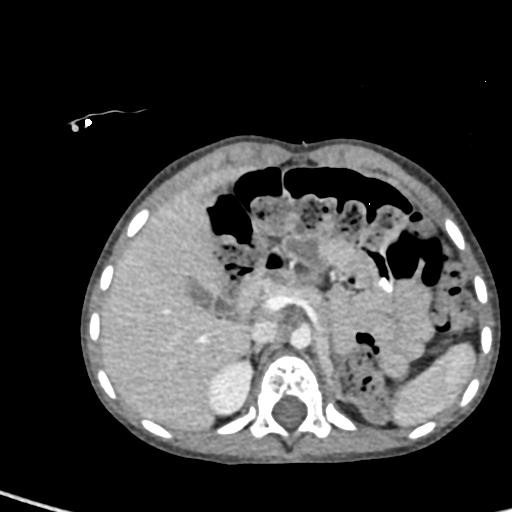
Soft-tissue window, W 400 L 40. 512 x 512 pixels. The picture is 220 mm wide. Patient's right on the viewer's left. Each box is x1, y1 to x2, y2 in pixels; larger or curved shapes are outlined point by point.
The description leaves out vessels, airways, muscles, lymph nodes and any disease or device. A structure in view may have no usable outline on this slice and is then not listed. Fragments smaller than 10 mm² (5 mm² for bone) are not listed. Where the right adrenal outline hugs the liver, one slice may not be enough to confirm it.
Axial CT, 3 y, boy, with contrast.
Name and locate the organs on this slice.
Liver: outline [226, 168, 237, 171, 205, 196, 202, 207, 203, 223, 223, 291, 212, 291, 198, 277, 190, 275, 183, 282, 183, 293, 188, 302, 202, 312, 224, 322, 246, 325, 249, 347, 241, 357, 218, 367, 207, 383, 206, 400, 212, 413, 211, 424, 196, 431, 181, 431, 142, 417, 130, 409, 116, 392, 102, 360, 101, 306, 112, 282, 118, 257, 147, 221, 179, 192]; 41.8 cm²
Gallbladder: outline [189, 278, 197, 279, 210, 292, 217, 294, 228, 300, 233, 305, 235, 310, 230, 313, 223, 313, 198, 307, 193, 304, 186, 293, 186, 282]; 1.7 cm²
Large intestine: outline [269, 164, 348, 165, 364, 169, 396, 185, 437, 230, 423, 237, 402, 227, 380, 250, 329, 235, 289, 233, 267, 249, 243, 277, 234, 296, 230, 297, 224, 287, 206, 223, 205, 203, 211, 193, 246, 170]; outline [366, 351, 371, 352, 376, 358, 386, 378, 386, 386, 389, 392, 389, 419, 382, 425, 376, 425, 368, 421, 358, 407, 340, 396, 336, 387, 335, 376, 339, 362, 346, 356]; outline [445, 244, 455, 252, 463, 267, 466, 275, 465, 286, 474, 298, 478, 310, 478, 319, 466, 333, 454, 337, 435, 355, 430, 356, 427, 351, 438, 338, 431, 310, 445, 268]; 40.5 cm²
Right kidney: outline [240, 360, 247, 360, 252, 370, 247, 395, 243, 403, 237, 409, 230, 413, 220, 415, 212, 410, 208, 401, 208, 386, 210, 380, 224, 366]; 3.4 cm²
Duodenum: outline [274, 249, 278, 250, 283, 255, 284, 268, 292, 274, 294, 280, 290, 284, 276, 283, 266, 287, 260, 293, 251, 315, 248, 317, 240, 317, 237, 314, 237, 304, 244, 280, 258, 267, 263, 258]; 3.2 cm²
Right adrenal gland: x1=248 y1=343 x2=261 y2=359
Pancreas: outline [273, 286, 316, 289, 321, 295, 319, 307, 315, 309, 304, 298, 294, 295, 274, 294, 269, 297, 266, 297, 265, 291]; x1=316 y1=336 x2=333 y2=378; 2.0 cm²
Spinal canal: outline [286, 397, 297, 399, 305, 408, 305, 414, 302, 420, 296, 425, 290, 427, 279, 422, 274, 413, 278, 403]
Small intestine: outline [402, 229, 422, 239, 436, 234, 441, 236, 444, 261, 429, 311, 434, 333, 422, 354, 409, 363, 407, 371, 400, 377, 393, 377, 384, 371, 377, 356, 369, 349, 347, 353, 338, 360, 335, 358, 330, 339, 323, 333, 323, 322, 328, 297, 341, 281, 330, 268, 318, 271, 298, 261, 282, 247, 282, 242, 290, 236, 309, 234, 344, 240, 381, 252]; 26.1 cm²
Stomach: x1=297 y1=272 x2=324 y2=285
Spleen: outline [460, 342, 471, 343, 476, 361, 459, 397, 427, 421, 406, 427, 398, 425, 392, 416, 392, 400, 396, 390, 423, 372, 450, 346]; 7.5 cm²
Bones: x1=90 y1=315 x2=99 y2=337; x1=98 y1=373 x2=113 y2=395; x1=100 y1=268 x2=112 y2=288; x1=128 y1=211 x2=147 y2=234; x1=144 y1=420 x2=167 y2=436; outline [285, 356, 298, 358, 307, 365, 317, 383, 321, 406, 324, 409, 332, 406, 353, 426, 345, 429, 332, 423, 327, 434, 322, 437, 311, 431, 302, 430, 300, 427, 306, 418, 307, 406, 300, 398, 286, 390, 271, 410, 274, 421, 283, 429, 283, 433, 268, 432, 257, 436, 252, 432, 255, 421, 253, 419, 237, 431, 222, 433, 220, 430, 224, 426, 243, 417, 250, 410, 258, 408, 258, 398, 266, 372, 276, 360]; x1=412 y1=423 x2=433 y2=437; x1=446 y1=222 x2=463 y2=247; x1=462 y1=381 x2=477 y2=403; x1=475 y1=278 x2=486 y2=301; x1=482 y1=329 x2=491 y2=350
Skin surface: outline [239, 135, 258, 135, 291, 142, 338, 138, 372, 142, 419, 165, 453, 199, 493, 276, 499, 302, 500, 342, 495, 368, 485, 393, 471, 413, 449, 433, 416, 451, 382, 459, 347, 463, 223, 464, 181, 457, 146, 443, 122, 425, 101, 402, 86, 370, 80, 326, 86, 289, 108, 237, 131, 202, 164, 167, 197, 148]